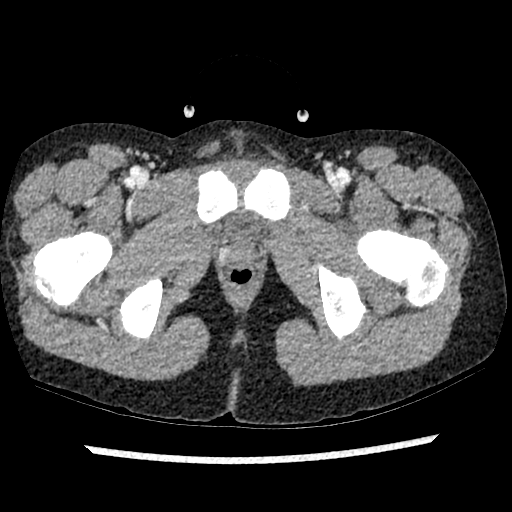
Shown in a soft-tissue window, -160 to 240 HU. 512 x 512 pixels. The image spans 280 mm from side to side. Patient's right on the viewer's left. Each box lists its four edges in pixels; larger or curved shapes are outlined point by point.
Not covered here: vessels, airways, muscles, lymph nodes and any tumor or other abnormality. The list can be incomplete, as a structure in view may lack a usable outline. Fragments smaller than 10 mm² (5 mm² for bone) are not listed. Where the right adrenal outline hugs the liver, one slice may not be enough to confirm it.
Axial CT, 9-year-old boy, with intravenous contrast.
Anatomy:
[{"structure": "bladder", "location": ["left=218, top=209, right=267, bottom=241"]},
{"structure": "rectum", "location": ["left=225, top=264, right=256, bottom=289"]},
{"structure": "prostate gland", "location": ["left=222, top=243, right=259, bottom=263"]},
{"structure": "upper right femur", "location": ["outline (83, 232) (96, 234) (109, 242) (112, 250) (109, 261) (82, 288) (71, 303) (67, 305) (54, 303) (44, 298) (36, 287) (34, 258) (37, 252) (49, 242) (70, 238)"]},
{"structure": "upper left femur", "location": ["outline (372, 230) (390, 231) (417, 238) (434, 247) (448, 267) (443, 286) (436, 298) (422, 306) (408, 303) (404, 295) (407, 287) (404, 280) (387, 277) (364, 261) (358, 250) (358, 241) (365, 233)"]},
{"structure": "remaining bones", "location": ["left=120, top=279, right=162, bottom=338", "left=197, top=170, right=238, bottom=222", "left=243, top=169, right=290, bottom=220", "left=318, top=265, right=365, bottom=338"]},
{"structure": "body surface (skin)", "location": ["outline (219, 120) (258, 122) (306, 136) (359, 129) (401, 130) (430, 138) (450, 151) (470, 173) (485, 200) (495, 229) (507, 287) (503, 318) (489, 354) (468, 371) (398, 403) (344, 418) (299, 425) (149, 417) (92, 401) (36, 379) (22, 358) (1, 298) (1, 212) (24, 152) (43, 136) (75, 124) (120, 123) (162, 134) (178, 134)"]}]